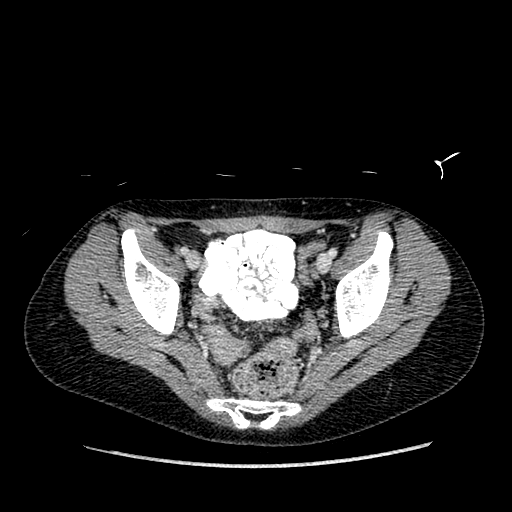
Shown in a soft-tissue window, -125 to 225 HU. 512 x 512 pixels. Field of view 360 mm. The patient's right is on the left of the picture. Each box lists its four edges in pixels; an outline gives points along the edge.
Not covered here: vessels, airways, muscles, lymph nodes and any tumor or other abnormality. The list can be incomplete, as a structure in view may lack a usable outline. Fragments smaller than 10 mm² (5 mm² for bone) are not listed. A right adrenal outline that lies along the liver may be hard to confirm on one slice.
CT, axial slice, 13-year-old girl, with intravenous and oral contrast.
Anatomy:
Large intestine: outline (197, 295) (218, 300) (218, 307) (212, 310) (215, 323) (223, 324) (233, 336) (250, 342) (248, 353) (240, 355) (231, 365) (220, 365) (215, 361) (210, 351) (207, 339) (202, 333) (202, 321) (194, 308) (193, 301); outline (307, 309) (310, 309) (314, 314) (317, 325) (317, 335) (309, 341) (299, 342) (297, 344) (296, 352) (294, 354) (269, 352) (265, 347) (266, 342) (274, 336) (289, 337) (292, 331) (299, 328) (303, 323) (304, 311); outline (316, 240) (322, 240) (325, 244) (325, 247) (317, 253) (309, 255) (306, 259) (308, 264) (309, 277) (314, 284) (313, 287) (306, 287) (300, 282) (298, 278) (296, 251) (299, 246); 17.9 cm². The small intestine is at outline (256, 229) (293, 240) (295, 267) (292, 282) (297, 289) (297, 302) (282, 317) (243, 320) (221, 297) (207, 295) (199, 282) (207, 268) (205, 248) (209, 242); 34.9 cm². Rectum at left=232, top=352, right=298, bottom=398; 12.3 cm². Bones: outline (127, 229) (134, 230) (142, 255) (158, 270) (170, 277) (179, 288) (177, 315) (173, 330) (168, 334) (158, 331) (144, 319) (128, 291) (121, 244) (122, 235); outline (215, 398) (221, 400) (246, 399) (268, 402) (281, 401) (297, 404) (300, 407) (300, 410) (293, 415) (281, 415) (271, 427) (263, 428) (260, 424) (274, 413) (272, 410) (254, 413) (251, 411) (239, 409) (238, 411) (249, 422) (249, 425) (242, 428) (237, 426) (232, 417) (225, 410) (213, 410) (207, 404) (210, 400); outline (380, 231) (386, 232) (392, 241) (388, 260) (389, 283) (386, 299) (372, 323) (353, 335) (343, 336) (339, 330) (336, 309) (337, 285) (344, 276) (362, 264) (374, 252). Skin surface at outline (142, 198) (361, 198) (401, 208) (439, 232) (467, 267) (483, 306) (483, 336) (477, 357) (456, 385) (415, 409) (352, 435) (296, 447) (239, 446) (204, 441) (66, 391) (45, 378) (28, 354) (24, 341) (24, 317) (28, 303) (50, 263) (93, 216) (118, 202).